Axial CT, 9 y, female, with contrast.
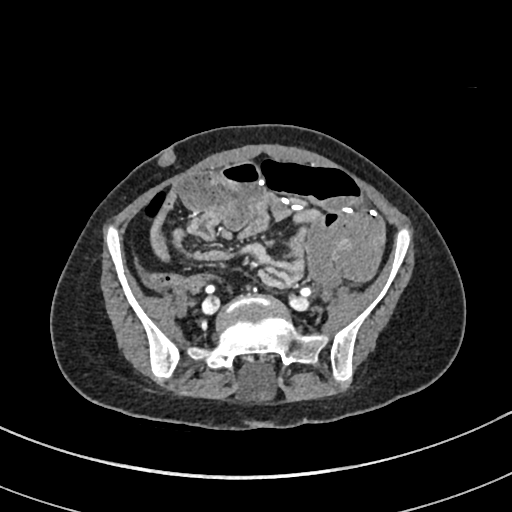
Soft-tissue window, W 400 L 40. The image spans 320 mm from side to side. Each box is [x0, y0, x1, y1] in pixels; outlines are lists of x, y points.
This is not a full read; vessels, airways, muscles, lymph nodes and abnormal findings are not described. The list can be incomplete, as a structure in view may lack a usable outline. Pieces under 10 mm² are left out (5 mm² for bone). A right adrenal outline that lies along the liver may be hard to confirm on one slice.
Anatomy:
The large intestine is at outline 264,158 338,168 358,182 362,198 380,212 385,224 384,251 370,280 348,280 333,288 317,285 308,264 308,230 327,211 305,197 269,189 257,198 253,220 238,230 225,225 218,208 193,211 177,194 160,228 170,257 164,261 154,253 149,238 151,226 141,217 144,204 154,192 187,174 242,161 257,163; outline 151,272 169,273 181,277 189,277 203,273 214,274 224,278 231,286 233,292 231,294 228,294 222,285 216,280 208,282 200,291 195,294 192,294 186,288 177,285 172,285 161,289 155,289 148,283 146,279 146,276. Small intestine at outline 265,192 303,198 322,213 320,217 303,225 307,227 304,273 292,286 280,288 262,281 258,275 260,263 249,252 231,259 196,261 174,247 172,239 176,228 183,228 203,212 218,210 220,221 214,225 215,239 206,241 199,235 188,234 182,241 188,252 223,250 234,253 246,244 258,242 273,258 279,259 290,253 292,249 287,243 288,239 300,226 293,222 290,215 273,221 267,229 251,237 237,238 256,219 258,200. The bones are at outline 111,227 117,232 123,274 133,297 148,318 177,349 179,357 170,375 167,377 157,376 152,371 150,344 146,329 128,301 108,247 107,236; outline 268,318 285,320 300,335 324,336 326,342 314,356 314,361 312,363 293,361 285,364 278,353 271,351 261,353 251,350 247,353 236,354 230,367 223,365 213,367 206,360 190,355 188,352 193,346 204,349 211,346 229,327 238,322 255,325; outline 249,298 262,298 266,300 268,303 265,305 261,302 251,301 249,303 241,303 228,311 229,307 232,304 240,300; outline 403,230 407,232 409,238 403,258 385,293 362,320 355,333 351,356 350,376 343,380 337,379 334,375 331,357 334,338 337,333 359,316 382,291 392,270 398,235. Skin surface at outline 251,124 287,124 326,134 376,165 422,207 445,241 463,286 465,327 455,357 428,386 390,405 337,421 284,429 226,433 129,417 91,403 62,373 50,335 54,292 86,223 126,176 162,150 200,132.